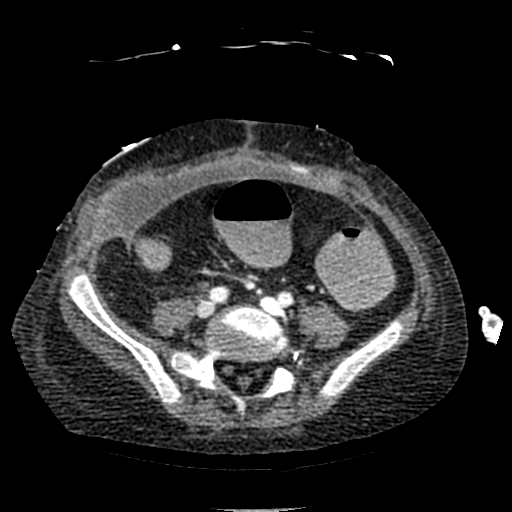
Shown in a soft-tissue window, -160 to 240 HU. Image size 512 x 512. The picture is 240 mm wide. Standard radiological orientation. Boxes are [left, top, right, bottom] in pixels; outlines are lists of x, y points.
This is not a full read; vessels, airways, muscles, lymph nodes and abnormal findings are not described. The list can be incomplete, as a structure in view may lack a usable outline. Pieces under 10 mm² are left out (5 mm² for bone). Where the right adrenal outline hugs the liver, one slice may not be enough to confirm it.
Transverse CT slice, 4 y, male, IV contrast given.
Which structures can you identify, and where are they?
The large intestine is at [132, 235, 172, 272]; outline 250,178 279,183 293,204 293,250 289,261 278,268 258,269 243,262 225,245 214,228 212,211 218,195 231,184; outline 354,223 366,224 377,232 387,249 395,275 393,290 378,303 359,311 345,309 337,303 321,281 314,265 314,256 321,244 340,227. Bones at outline 83,275 87,278 99,304 112,322 130,338 153,352 163,372 179,393 174,401 168,402 162,399 156,385 132,351 91,320 72,298 70,294 72,283 77,277; outline 213,352 216,352 217,354 211,358 213,367 213,378 211,380 212,387 202,386 198,379 184,373 178,372 172,364 172,358 175,354 188,355 199,363; [224, 308, 280, 339]; outline 279,368 286,370 293,377 291,387 286,391 281,391 266,396 266,392 273,383 274,374 276,370; outline 395,322 400,326 396,341 369,360 342,389 338,390 333,395 327,395 324,392 324,387 339,365 382,334. Skin surface: outline 218,118 291,123 330,132 386,173 421,211 451,261 467,305 466,326 471,333 457,379 430,408 375,435 320,449 261,455 207,455 82,435 65,425 47,403 19,351 14,320 62,220 90,178 123,148 177,126.